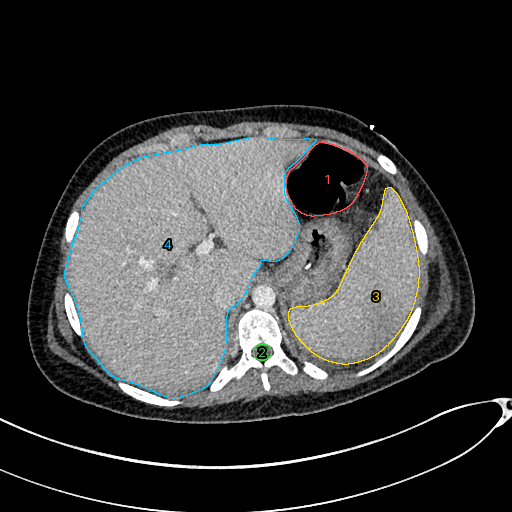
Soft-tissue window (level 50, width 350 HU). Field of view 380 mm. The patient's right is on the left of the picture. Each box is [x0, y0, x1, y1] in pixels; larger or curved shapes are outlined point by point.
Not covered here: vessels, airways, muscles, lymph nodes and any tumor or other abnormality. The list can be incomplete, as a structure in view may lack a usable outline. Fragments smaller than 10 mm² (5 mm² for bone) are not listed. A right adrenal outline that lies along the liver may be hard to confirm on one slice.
Pediatric CT, axial slice, female, 15 years old, with contrast.
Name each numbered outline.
1: large bowel
2: vertebral canal
3: spleen
4: liver
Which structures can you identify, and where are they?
The vertebral canal is at [253, 343, 271, 360]. The liver is at outline 249,137 316,139 284,175 284,194 299,223 291,249 279,260 261,260 243,297 229,309 225,350 206,387 174,398 112,376 84,344 78,310 64,278 82,206 102,182 133,160 199,144 220,144; area 233.8 cm². The spleen is at outline 387,187 399,196 415,241 419,278 413,307 399,332 375,355 348,364 328,361 311,352 298,339 289,323 288,311 292,307 319,303 336,291 356,249 380,211; area 66.0 cm². Stomach: outline 325,216 339,218 350,232 352,247 347,263 327,295 311,303 289,305 273,281 270,270 291,253 307,220; area 26.6 cm². Large bowel: outline 318,142 334,144 352,152 366,164 367,171 357,196 349,206 334,213 311,216 294,208 286,193 285,183 289,170; area 24.8 cm². Bone at outline 67,294 72,299 78,317 80,327 79,334 72,327 66,313 64,299; [65, 212, 78, 241]; outline 121,383 127,384 145,392 153,394 165,400 175,400 178,403 171,406 166,406 142,401 126,393 120,387 119,385; outline 256,309 268,313 276,321 281,334 279,346 287,359 293,363 296,372 293,374 288,373 275,364 266,367 264,363 273,355 274,351 269,344 260,342 251,349 250,355 261,366 248,368 240,377 233,376 221,388 212,391 211,385 223,368 230,370 237,367 244,352 239,344 238,324 246,313; [261, 373, 270, 390]; outline 306,362 313,364 325,372 326,376 322,379 312,377 304,370; outline 417,308 419,308 420,310 417,324 405,343 383,363 372,370 360,375 359,374 362,371 372,366 392,350 409,319; [378, 156, 395, 173]; [414, 221, 427, 253]. The body surface (skin) is at outline 272,104 317,106 353,116 386,138 425,181 457,236 471,276 475,307 471,329 463,344 451,355 419,373 351,403 318,413 263,421 204,424 138,419 90,405 55,387 43,374 32,353 28,335 28,300 46,229 60,197 82,161 112,134 150,118.